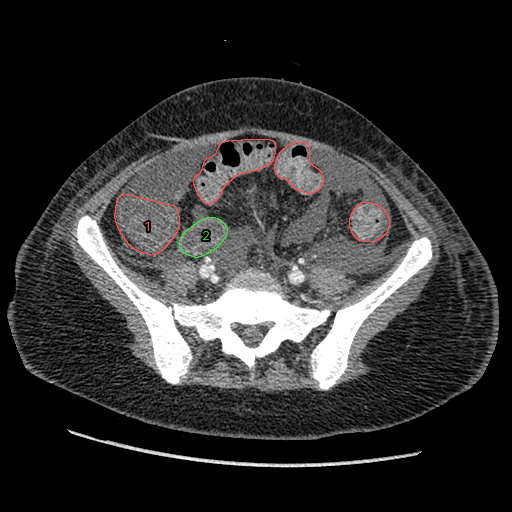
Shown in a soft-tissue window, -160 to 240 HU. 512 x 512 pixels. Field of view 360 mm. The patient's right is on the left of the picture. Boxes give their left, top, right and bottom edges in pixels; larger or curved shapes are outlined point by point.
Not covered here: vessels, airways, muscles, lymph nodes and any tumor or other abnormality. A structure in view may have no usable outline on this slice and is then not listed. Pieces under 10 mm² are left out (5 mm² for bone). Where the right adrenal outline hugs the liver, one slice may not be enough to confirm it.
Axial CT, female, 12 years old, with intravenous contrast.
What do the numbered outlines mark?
1: large intestine
2: small intestine
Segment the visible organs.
| Label | Position |
|---|---|
| Large intestine | outline (122, 194) (176, 207) (179, 227) (170, 242) (158, 253) (147, 254) (134, 249) (120, 233) (114, 213) (116, 201); outline (242, 139) (273, 140) (275, 142) (273, 160) (264, 167) (235, 176) (225, 185) (215, 201) (205, 203) (194, 187) (194, 177) (200, 172) (204, 160) (216, 152) (221, 142); outline (293, 142) (306, 142) (309, 145) (310, 162) (321, 171) (323, 180) (322, 185) (318, 190) (312, 193) (295, 189) (287, 180) (279, 177) (274, 170) (274, 164) (279, 152); outline (361, 202) (371, 202) (377, 204) (384, 209) (389, 218) (389, 226) (387, 232) (379, 239) (374, 241) (361, 241) (358, 240) (350, 230) (350, 215) (353, 209); 44.2 cm² |
| Small intestine | outline (206, 217) (218, 218) (226, 225) (227, 233) (225, 237) (216, 248) (204, 255) (194, 257) (186, 254) (179, 247) (180, 237) (193, 224); 6.9 cm² |
| Bones | outline (84, 216) (95, 222) (121, 272) (144, 293) (171, 308) (172, 316) (174, 304) (205, 306) (218, 300) (229, 289) (236, 288) (276, 293) (296, 307) (319, 312) (328, 310) (329, 314) (300, 341) (286, 338) (264, 356) (255, 355) (251, 366) (227, 353) (218, 337) (205, 339) (191, 325) (174, 318) (174, 325) (188, 346) (191, 358) (179, 380) (169, 382) (157, 365) (151, 336) (141, 312) (78, 242) (77, 227) with a hole (260, 318) (271, 319) (274, 328) (256, 350) (247, 350) (229, 335) (234, 321) (253, 324); outline (422, 238) (426, 238) (430, 243) (431, 257) (366, 317) (354, 335) (343, 372) (332, 385) (321, 388) (320, 382) (313, 376) (313, 367) (317, 366) (316, 362) (312, 361) (312, 354) (332, 328) (337, 312) (361, 301) (377, 289) (398, 268) (413, 243) |
| Skin surface | outline (243, 77) (298, 82) (349, 105) (405, 152) (449, 202) (489, 267) (499, 308) (497, 337) (489, 359) (479, 378) (463, 393) (411, 421) (377, 431) (349, 432) (322, 439) (241, 439) (186, 433) (144, 423) (47, 383) (27, 368) (8, 317) (16, 257) (59, 188) (94, 151) (162, 100) (197, 84) |